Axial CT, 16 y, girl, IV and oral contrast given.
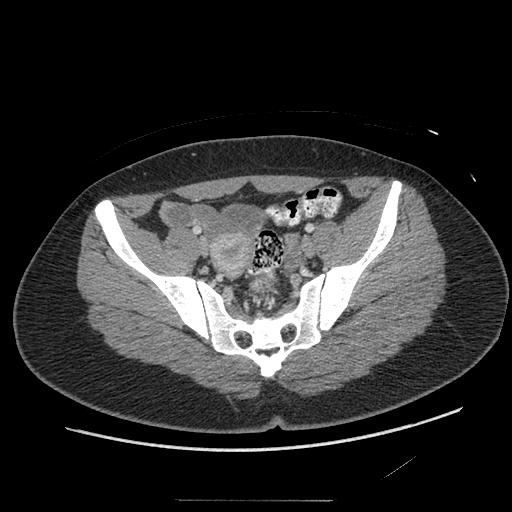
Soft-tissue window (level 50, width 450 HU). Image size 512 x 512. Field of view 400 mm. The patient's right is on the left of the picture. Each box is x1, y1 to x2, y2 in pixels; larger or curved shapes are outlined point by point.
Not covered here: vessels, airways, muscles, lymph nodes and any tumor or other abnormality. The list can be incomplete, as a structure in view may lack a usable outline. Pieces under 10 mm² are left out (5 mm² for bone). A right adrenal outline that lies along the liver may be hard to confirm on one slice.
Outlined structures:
[{"structure": "large intestine", "location": ["x1=246 y1=229 x2=284 y2=291", "x1=266 y1=186 x2=341 y2=227"]},
{"structure": "urinary bladder", "location": ["x1=220 y1=204 x2=266 y2=229"]},
{"structure": "uterus and cervix", "location": ["x1=210 y1=232 x2=252 y2=278"]},
{"structure": "gonads (ovaries)", "location": ["outline [168, 201, 180, 202, 189, 205, 207, 204, 213, 207, 217, 213, 219, 228, 221, 231, 220, 233, 213, 237, 208, 237, 204, 233, 202, 222, 197, 218, 192, 219, 183, 226, 170, 226, 166, 224, 160, 216, 159, 209, 164, 202]", "x1=285 y1=245 x2=300 y2=271"]},
{"structure": "bones", "location": ["outline [394, 181, 401, 184, 401, 189, 396, 224, 389, 241, 364, 268, 348, 304, 331, 326, 324, 330, 317, 322, 319, 341, 308, 348, 292, 350, 270, 376, 262, 375, 260, 366, 247, 356, 217, 351, 212, 344, 207, 318, 207, 338, 184, 323, 161, 290, 114, 251, 95, 213, 100, 202, 109, 200, 126, 241, 149, 270, 158, 275, 183, 275, 196, 282, 202, 281, 220, 296, 230, 317, 251, 325, 259, 319, 274, 320, 293, 311, 300, 303, 300, 293, 306, 283, 333, 267, 351, 265, 364, 255, 376, 234] with a hole [288, 323, 297, 332, 291, 342, 284, 342, 281, 330] with a hole [239, 330, 252, 337, 253, 343, 244, 350, 234, 340, 234, 333] with a hole [276, 346, 279, 351, 269, 357, 256, 352, 257, 349]"]},
{"structure": "skin surface", "location": ["outline [274, 135, 312, 136, 365, 148, 416, 166, 448, 190, 483, 227, 509, 278, 509, 296, 491, 348, 458, 379, 414, 403, 356, 423, 314, 431, 270, 429, 251, 435, 200, 435, 158, 429, 97, 413, 63, 397, 42, 382, 27, 366, 16, 343, 12, 319, 14, 301, 28, 264, 69, 205, 101, 178, 165, 150, 204, 140]"]}]